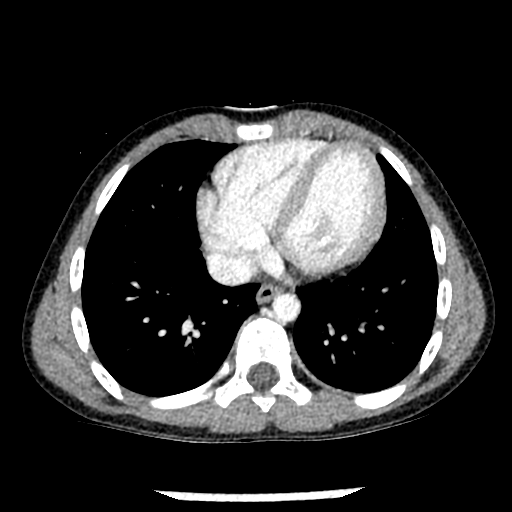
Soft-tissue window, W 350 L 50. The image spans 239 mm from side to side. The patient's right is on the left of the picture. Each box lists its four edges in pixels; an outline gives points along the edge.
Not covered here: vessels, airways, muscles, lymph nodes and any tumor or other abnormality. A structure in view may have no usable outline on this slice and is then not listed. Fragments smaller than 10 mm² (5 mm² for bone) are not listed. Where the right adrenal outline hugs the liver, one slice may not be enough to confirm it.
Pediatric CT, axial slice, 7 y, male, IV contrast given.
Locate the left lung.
Outline (381, 159) (405, 183) (425, 221) (435, 261) (437, 292) (431, 330) (415, 364) (386, 387) (358, 391) (337, 387) (321, 379) (298, 352) (294, 329) (302, 313) (299, 291) (331, 285) (335, 295) (338, 292) (337, 282) (355, 272) (381, 240) (388, 221) (386, 174) (380, 164) with a hole (358, 316) (372, 322) (363, 336) (355, 329) with a hole (327, 321) (336, 328) (336, 335) (329, 346) (323, 346) (321, 340) (326, 334) (319, 333).
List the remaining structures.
Spinal canal: left=247, top=364, right=278, bottom=388
Right lung: outline (191, 140) (231, 146) (209, 165) (195, 190) (193, 217) (199, 239) (196, 249) (201, 254) (207, 275) (220, 286) (257, 285) (253, 296) (255, 309) (240, 323) (225, 356) (202, 383) (176, 393) (152, 395) (123, 385) (96, 352) (82, 301) (84, 261) (96, 225) (126, 175) (159, 148) with a hole (188, 313) (202, 332) (194, 341) (198, 366) (191, 348) (181, 347) (184, 339) (179, 335) (179, 327)
Heart: outline (284, 137) (329, 143) (336, 140) (363, 143) (384, 176) (386, 218) (381, 234) (360, 261) (303, 285) (286, 286) (273, 279) (235, 286) (221, 284) (209, 274) (199, 248) (202, 241) (196, 216) (198, 188) (217, 161) (238, 146)
Esophagus: left=256, top=283, right=284, bottom=304
Bones: left=69, top=248, right=83, bottom=290; left=71, top=307, right=88, bottom=351; outline (92, 362) (99, 364) (113, 378) (118, 385) (122, 396) (120, 399) (110, 393) (100, 383) (92, 371); outline (124, 165) (127, 166) (125, 173) (104, 206) (97, 213) (96, 205) (100, 194) (113, 175); outline (211, 380) (212, 381) (203, 392) (204, 394) (211, 394) (207, 398) (195, 403) (179, 408) (166, 409) (155, 407) (151, 403) (153, 400) (159, 398) (172, 396) (193, 390); outline (258, 318) (266, 318) (279, 324) (285, 332) (290, 349) (291, 372) (295, 380) (311, 394) (304, 404) (299, 405) (287, 395) (271, 391) (280, 379) (279, 371) (275, 365) (264, 360) (252, 364) (246, 373) (245, 378) (252, 387) (252, 391) (238, 395) (225, 407) (216, 402) (216, 390) (226, 384) (236, 372) (237, 344) (240, 334) (245, 326); left=220, top=365, right=228, bottom=374; left=237, top=124, right=272, bottom=139; left=252, top=396, right=275, bottom=412; outline (399, 385) (404, 385) (404, 390) (399, 396) (384, 406) (377, 408) (363, 408) (355, 402) (355, 399) (358, 396) (380, 392); outline (382, 148) (388, 149) (403, 164) (410, 177) (410, 183) (408, 183) (400, 175) (385, 157) (382, 153); outline (439, 331) (441, 332) (442, 336) (440, 346) (429, 365) (422, 372) (420, 372) (420, 363) (424, 350) (432, 336); left=431, top=226, right=446, bottom=263; left=437, top=279, right=452, bottom=318
Skin surface: outline (295, 102) (338, 105) (377, 120) (404, 139) (444, 187) (479, 251) (494, 300) (491, 337) (470, 373) (440, 401) (403, 423) (349, 437) (313, 441) (199, 443) (151, 437) (93, 423) (52, 397) (27, 365) (22, 346) (24, 315) (50, 244) (76, 193) (95, 166) (132, 131) (176, 110) (198, 106) (256, 107)